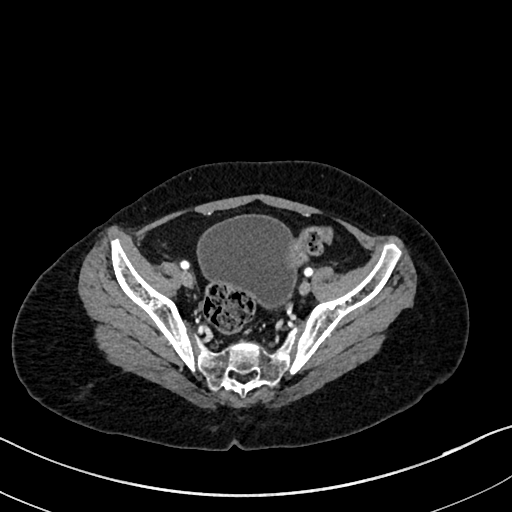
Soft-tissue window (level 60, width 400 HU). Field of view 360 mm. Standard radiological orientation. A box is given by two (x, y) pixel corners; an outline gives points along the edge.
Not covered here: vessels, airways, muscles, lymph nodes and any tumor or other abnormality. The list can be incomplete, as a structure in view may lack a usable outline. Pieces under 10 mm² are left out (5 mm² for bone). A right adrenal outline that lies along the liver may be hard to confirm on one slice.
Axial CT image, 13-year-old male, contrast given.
Structures:
Bladder: outline (244, 215) (271, 217) (290, 232) (295, 282) (288, 299) (277, 307) (267, 307) (245, 291) (210, 280) (198, 262) (196, 252) (202, 234) (230, 218). Rectum at (201, 283)-(255, 334). Large bowel at (292, 225)-(333, 267). Bone: outline (116, 239) (133, 268) (143, 280) (174, 303) (191, 347) (193, 370) (180, 357) (149, 314) (132, 300) (118, 283) (112, 263) (112, 241); outline (294, 329) (296, 332) (288, 352) (289, 364) (280, 374) (281, 377) (273, 384) (263, 383) (253, 387) (246, 392) (244, 397) (233, 389) (226, 389) (223, 386) (218, 391) (212, 391) (206, 385) (206, 378) (198, 370) (198, 357) (201, 352) (198, 341) (212, 354) (230, 346) (248, 343) (258, 346) (268, 356) (271, 356) (280, 350) with a hole (256, 367) (259, 369) (258, 377) (246, 384) (240, 384) (227, 377) (229, 369) (236, 373) (247, 373); outline (387, 244) (394, 244) (399, 249) (400, 254) (382, 288) (370, 300) (344, 315) (306, 362) (297, 371) (291, 373) (290, 368) (298, 352) (298, 342) (313, 309) (323, 302) (345, 295) (361, 283) (378, 262) (384, 246). The body surface (skin) is at outline (276, 160) (320, 162) (359, 178) (412, 216) (436, 241) (461, 284) (469, 316) (463, 356) (445, 380) (411, 407) (353, 435) (306, 447) (252, 451) (178, 449) (103, 433) (58, 415) (29, 394) (14, 367) (12, 333) (28, 292) (53, 262) (120, 209) (180, 172) (216, 162).